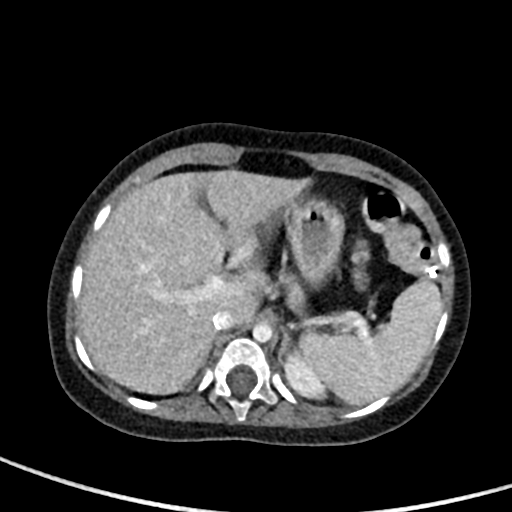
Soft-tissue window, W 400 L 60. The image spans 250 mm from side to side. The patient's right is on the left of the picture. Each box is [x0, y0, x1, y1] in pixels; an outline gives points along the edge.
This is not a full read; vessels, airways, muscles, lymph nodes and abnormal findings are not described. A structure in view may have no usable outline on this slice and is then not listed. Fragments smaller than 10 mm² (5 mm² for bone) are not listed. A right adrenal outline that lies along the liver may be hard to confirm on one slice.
Axial CT image, male, 3 years old, with contrast.
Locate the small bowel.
Outline 374,192 391,192 401,199 405,206 403,217 420,228 423,238 435,247 442,271 440,281 429,276 411,275 387,258 388,251 384,238 368,227 363,215 364,200 368,194.
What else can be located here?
- Liver: outline 208,171 239,171 292,180 310,178 313,182 256,224 241,243 223,250 220,264 228,271 239,269 253,256 261,256 268,261 264,272 271,282 261,291 252,322 239,325 231,310 216,311 211,316 216,333 194,375 177,391 156,394 126,387 94,366 82,338 78,307 88,252 104,224 133,192 166,176
- Right adrenal: [200, 345, 211, 366]
- Stomach: outline 252,233 255,233 258,241 257,250 247,257 239,267 231,270 225,268 222,264 225,251 241,245; outline 309,197 322,197 334,202 345,219 345,238 341,255 331,278 319,290 311,289 303,281 294,262 289,241 291,214 301,201
- Vertebral canal: outline 237,365 246,365 250,367 255,373 257,379 255,385 249,393 245,397 241,398 236,397 232,394 226,382 226,376 228,372
- Left adrenal: [278, 326, 290, 364]
- Pancreas: outline 285,272 292,272 297,277 303,288 309,311 309,316 306,319 300,320 297,315 284,302 282,281 284,279 283,273
- Left kidney: outline 293,348 297,351 301,358 322,382 327,394 327,397 324,400 314,399 301,395 290,386 285,372 285,358
- Spleen: outline 421,278 427,278 437,286 441,302 440,320 422,361 393,392 363,404 343,401 304,358 300,338 312,333 321,336 352,335 367,340 388,326 398,297
- Large bowel: outline 359,237 366,238 371,244 371,256 369,264 371,284 368,291 363,294 359,294 355,291 351,281 352,265 350,261 350,255 352,245 354,241
- Bone: [72, 266, 82, 296]; [76, 338, 92, 368]; [94, 206, 109, 229]; [128, 398, 156, 409]; outline 243,338 255,343 263,353 269,371 269,377 267,379 268,386 276,398 274,403 267,403 260,397 250,398 249,395 258,382 258,378 254,370 244,363 235,365 226,374 225,382 230,391 227,397 218,394 215,400 210,400 210,393 216,390 217,380 215,375 203,389 199,389 208,370 212,373 214,372 230,343; [229, 400, 249, 421]; outline 276,374 278,375 281,382 293,397 295,401 294,402 289,401 284,397 275,385 272,379 273,376; outline 385,397 387,399 383,404 369,413 354,417 346,416 347,414 365,408 375,401; [435, 314, 446, 340]; [438, 244, 448, 265]
- Body surface (skin): outline 209,122 326,132 370,142 389,150 415,168 445,206 467,255 471,284 469,319 459,353 445,379 429,401 401,426 368,441 335,446 289,446 249,441 158,441 129,435 102,424 64,391 50,351 47,299 54,261 70,223 99,182 132,151 172,130